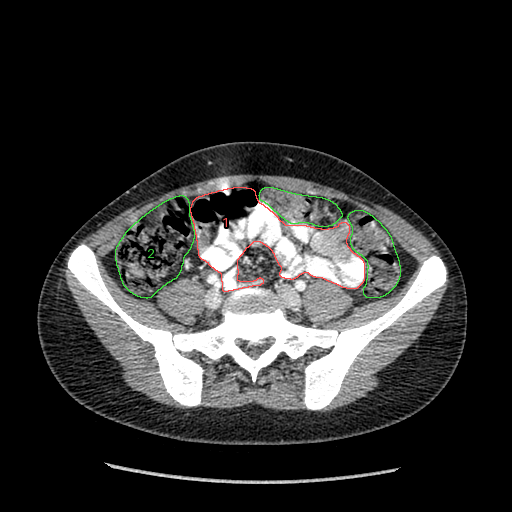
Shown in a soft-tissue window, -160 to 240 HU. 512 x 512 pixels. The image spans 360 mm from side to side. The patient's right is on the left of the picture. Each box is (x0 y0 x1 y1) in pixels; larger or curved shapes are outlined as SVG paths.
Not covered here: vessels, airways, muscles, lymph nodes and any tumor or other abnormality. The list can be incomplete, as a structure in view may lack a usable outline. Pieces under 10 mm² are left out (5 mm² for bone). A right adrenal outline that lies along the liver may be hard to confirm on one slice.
Transverse CT slice, 16-year-old female, IV and oral contrast given.
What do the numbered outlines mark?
1: small intestine
2: large intestine
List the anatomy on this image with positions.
- Large intestine: outline M179 195L185 196L189 202V215L194 230L191 247L183 258L176 278L151 297L137 296L122 283L115 260L116 246L125 232L142 216L162 202Z; (258 187 342 226); outline M354 210H363L381 223L391 236L399 260L400 276L396 285L380 297H366L363 294L368 266L367 261L350 244L352 227L347 216Z
- Small intestine: outline M233 187L253 189L258 201L286 225L327 229L346 222L349 225L347 245L364 262L363 282L357 288H346L307 272L293 279L281 277V267L272 251L261 242L254 241L237 260V279L252 281L260 277L263 283L223 291L221 274L198 255L190 207L198 196Z
- Skeleton: outline M81 245L93 253L110 295L130 317L144 326L167 330L173 335L210 330L221 324L228 312L251 314L276 309H280L293 324L340 332L375 320L389 311L402 299L424 262L432 256L443 263L445 281L368 342L349 367L339 391L322 408H308L304 399L307 395L306 368L333 349L318 345L310 346L295 358L281 351L258 370L254 380L229 353L212 359L197 349L181 350L182 356L202 370L200 402L189 406L175 400L166 390L154 346L84 287L69 269L68 260Z with a hole M267 336H272L275 341L257 359L247 356L235 344L239 337L257 343Z; (236 288 258 295)
- Outer skin contour: outline M232 142L290 144L335 156L389 190L417 213L446 244L459 266L465 285V342L450 379L422 409L384 429L338 441L275 446L210 445L166 439L104 419L75 401L56 380L40 346L36 318L44 280L60 250L93 215L148 175L196 150Z